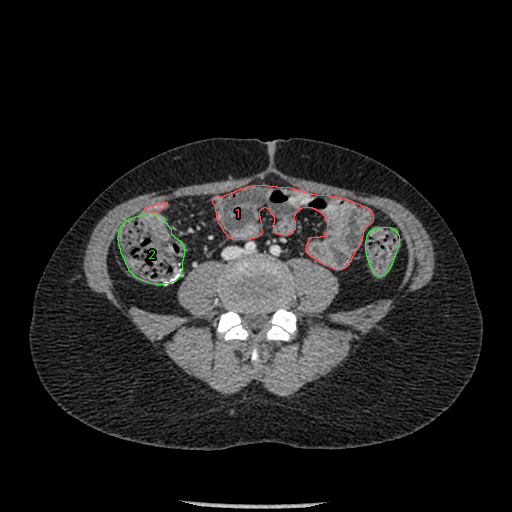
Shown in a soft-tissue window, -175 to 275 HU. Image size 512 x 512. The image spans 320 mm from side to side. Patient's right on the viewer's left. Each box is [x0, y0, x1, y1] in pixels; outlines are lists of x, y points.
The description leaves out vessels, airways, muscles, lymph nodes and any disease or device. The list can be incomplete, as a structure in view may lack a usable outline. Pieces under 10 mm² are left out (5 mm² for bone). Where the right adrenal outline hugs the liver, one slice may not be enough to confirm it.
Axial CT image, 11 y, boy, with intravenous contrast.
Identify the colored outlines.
1: small intestine
2: large intestine
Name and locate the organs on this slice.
The small intestine is at [144, 202, 167, 212]; outline 253,185 290,187 312,194 345,198 369,208 373,221 365,228 351,261 342,269 329,267 306,252 308,240 324,236 327,231 325,217 311,207 303,207 296,212 295,229 287,235 273,232 274,217 264,207 259,211 262,233 250,239 232,239 219,225 212,199. Large intestine: outline 145,213 161,217 171,229 171,233 184,246 181,274 175,281 156,284 137,278 128,270 120,252 117,239 120,226 126,220; [365, 227, 400, 276]. The bones are at [218, 312, 247, 339]; [268, 309, 295, 339]. The skin surface is at outline 207,138 307,138 343,146 399,174 435,208 465,257 483,325 475,369 461,393 444,412 409,435 365,447 306,449 278,443 252,443 197,451 152,447 111,437 77,420 53,400 34,367 29,330 36,288 55,248 86,208 120,176 162,152.